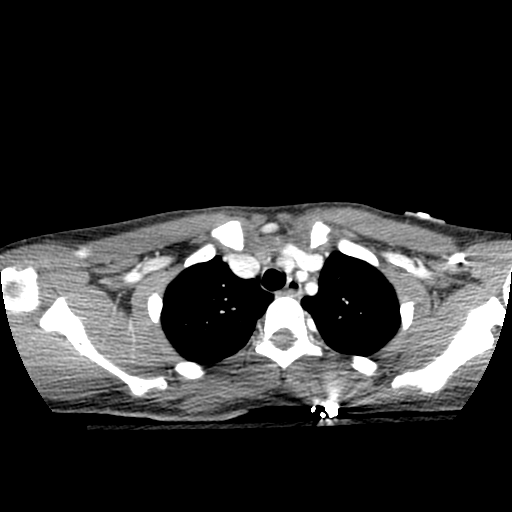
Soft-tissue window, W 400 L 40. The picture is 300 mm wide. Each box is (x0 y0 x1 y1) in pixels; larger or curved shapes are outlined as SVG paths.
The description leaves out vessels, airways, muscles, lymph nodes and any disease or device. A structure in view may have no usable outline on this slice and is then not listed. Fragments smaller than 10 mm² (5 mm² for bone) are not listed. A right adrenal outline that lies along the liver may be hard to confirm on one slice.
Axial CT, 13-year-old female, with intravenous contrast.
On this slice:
Spinal canal: (272 328 297 349)
Right lung: outline M216 257L236 277L254 280L271 295V300L255 320L245 343L236 351L216 361H194L178 350L164 330V298L168 287L185 270Z; 26.5 cm²
Left lung: outline M335 252L375 269L391 287L397 301V328L380 347L365 355L339 351L329 345L312 314L302 304L304 298L315 296L320 290V274Z; 22.9 cm²
Esophagus: (287 277 300 292)
Bones: (2 267 38 312); outline M59 297L65 299L70 311L80 319L90 343L105 359L130 376L146 380L161 377L166 383V386L164 388L157 386L150 387L142 394L137 395L121 378L88 357L81 355L65 335L57 331L47 332L39 324L40 319Z; (147 293 162 322); (176 362 202 378); outline M209 244L215 251L214 255L211 258L204 261H197L187 266L184 265V263L190 256Z; (212 220 243 247); outline M285 296L291 297L299 304L304 313L303 318L308 339L320 349L321 354L304 353L285 367H282L271 358L258 353L255 348L258 343L263 341L264 324L268 308L277 298Z with a hole M281 327L290 329L297 338L294 344L287 350L276 348L268 339Z; (307 318 314 330); (310 221 329 248); outline M342 240L351 242L371 252L377 259V265H374L364 259L353 255H349L341 251L338 245Z; (352 356 376 375); outline M492 296L497 298L504 313L500 324H494L490 329L494 338L490 348L458 366L443 385L435 391H423L420 387L410 384L392 386V382L397 376L423 369L440 356L447 349L453 336L464 325L469 311L484 304Z; (400 301 413 329); (503 275 509 302)
Skin surface: outline M303 202L361 203L389 212H414L423 217L432 216L452 224L504 232L510 236V297L504 305L501 332L475 388L460 408L439 405L426 411H415L393 407L359 413L346 405L326 402L269 407L234 417L210 414L186 419L59 413L51 409L25 367L1 300L0 250L3 246L41 234L106 225L169 210Z